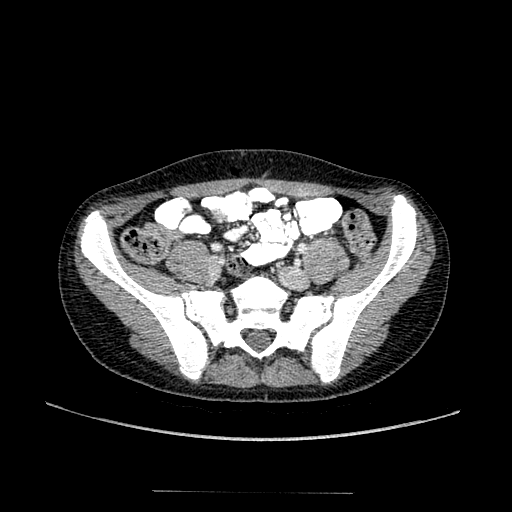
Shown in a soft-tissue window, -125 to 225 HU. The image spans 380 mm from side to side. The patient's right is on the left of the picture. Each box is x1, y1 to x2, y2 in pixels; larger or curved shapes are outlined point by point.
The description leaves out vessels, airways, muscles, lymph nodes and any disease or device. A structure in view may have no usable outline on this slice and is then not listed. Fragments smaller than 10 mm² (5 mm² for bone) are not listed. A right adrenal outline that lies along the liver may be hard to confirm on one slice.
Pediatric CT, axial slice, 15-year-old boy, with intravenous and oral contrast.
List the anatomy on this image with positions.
[{"structure": "large intestine", "location": ["outline [146, 224, 151, 224, 154, 226, 165, 240, 168, 247, 167, 255, 156, 264, 146, 264, 137, 261, 126, 254, 122, 250, 119, 243, 119, 235, 124, 228, 139, 227]", "outline [350, 208, 361, 208, 366, 212, 375, 236, 375, 243, 372, 252, 369, 257, 363, 260, 361, 260, 354, 254, 344, 233, 342, 217, 345, 212]"], "area": "15.3 cm²"},
{"structure": "small intestine", "location": ["outline [258, 187, 264, 187, 275, 196, 295, 199, 329, 196, 340, 204, 342, 211, 329, 229, 296, 239, 286, 253, 259, 265, 252, 274, 243, 277, 229, 275, 225, 260, 229, 253, 239, 252, 259, 238, 253, 224, 237, 241, 229, 241, 222, 235, 243, 224, 242, 221, 221, 221, 206, 235, 193, 233, 169, 242, 152, 216, 157, 207, 175, 198, 219, 196]"], "area": "48.1 cm²"},
{"structure": "bones", "location": ["outline [398, 195, 403, 196, 415, 212, 414, 247, 405, 263, 360, 312, 347, 340, 339, 372, 325, 382, 313, 367, 312, 339, 332, 321, 332, 315, 310, 332, 302, 350, 285, 345, 258, 357, 238, 345, 226, 347, 222, 340, 214, 345, 202, 324, 186, 314, 186, 301, 182, 298, 185, 318, 201, 332, 206, 344, 205, 363, 199, 370, 199, 376, 193, 379, 180, 369, 181, 364, 171, 342, 153, 312, 97, 268, 81, 247, 86, 219, 97, 211, 105, 222, 121, 268, 144, 289, 180, 298, 184, 292, 192, 290, 221, 292, 220, 307, 225, 320, 231, 323, 238, 318, 238, 306, 232, 290, 259, 276, 270, 280, 287, 294, 276, 311, 279, 320, 287, 323, 300, 298, 332, 296, 329, 307, 332, 313, 338, 298, 359, 293, 377, 277, 389, 256, 391, 211, 394, 197] with a hole [245, 327, 273, 328, 276, 337, 258, 354, 240, 336]"]},
{"structure": "skin surface", "location": ["outline [220, 150, 285, 150, 306, 154, 350, 170, 401, 182, 429, 205, 443, 227, 449, 247, 447, 293, 441, 315, 429, 338, 401, 368, 371, 387, 334, 399, 231, 403, 191, 399, 151, 389, 110, 371, 88, 352, 66, 316, 58, 286, 58, 255, 72, 216, 86, 199, 100, 190, 190, 156]"]}]